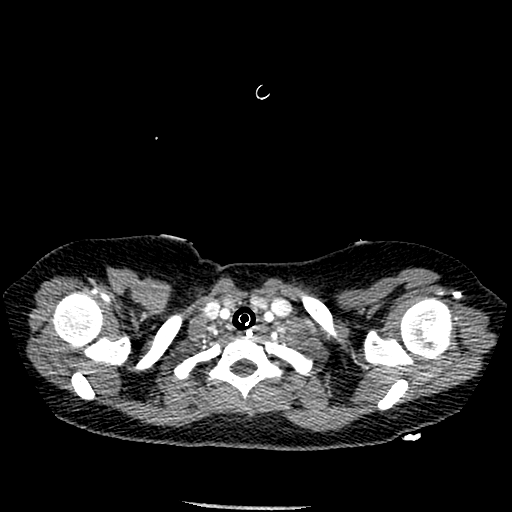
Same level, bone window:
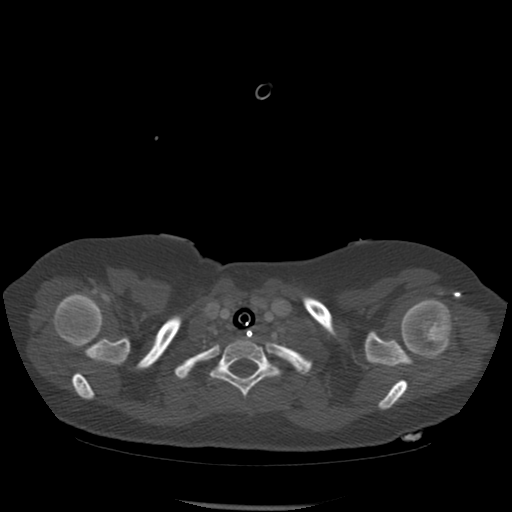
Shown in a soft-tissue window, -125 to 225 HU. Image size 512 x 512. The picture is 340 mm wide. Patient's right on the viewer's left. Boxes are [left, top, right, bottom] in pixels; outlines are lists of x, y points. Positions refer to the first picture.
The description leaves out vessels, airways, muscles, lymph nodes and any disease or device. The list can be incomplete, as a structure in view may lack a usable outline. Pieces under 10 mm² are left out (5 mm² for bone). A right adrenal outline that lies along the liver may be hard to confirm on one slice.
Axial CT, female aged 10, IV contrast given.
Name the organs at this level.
Spinal canal and esophagus.
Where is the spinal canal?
At [232, 360, 255, 376].
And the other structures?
- Esophagus: [239, 328, 260, 338]
- Bones: [54, 293, 102, 346]; outline 77,372 79,372 86,379 92,389 94,394 92,398 83,398 77,393 72,385 72,377; [84, 337, 130, 364]; outline 174,316 177,316 180,319 180,326 170,343 162,354 150,366 144,368 137,367 140,360 150,350 153,345 158,330 170,318; outline 216,344 219,345 220,351 214,357 211,357 206,360 197,361 190,369 187,375 182,379 180,379 175,374 174,370 185,360; outline 243,338 252,339 256,345 261,346 268,361 280,371 277,376 265,377 258,381 248,390 245,396 229,382 217,378 209,378 210,372 217,366 226,346 236,339 with a hole 241,357 250,359 258,367 250,376 245,378 241,378 229,370 229,366; outline 267,342 275,342 279,345 285,345 286,347 296,351 305,359 309,360 311,362 311,367 307,372 308,374 300,373 286,359 273,353 269,353 266,350 265,345; outline 305,297 318,300 328,309 331,315 332,327 334,332 333,333 330,333 326,330 307,311 304,306 303,300; [364, 332, 411, 366]; outline 402,379 407,382 407,388 405,392 390,407 384,409 380,408 378,406 379,401 386,395 391,387 398,380; [401, 299, 451, 357]
- Skin surface: outline 140,235 181,238 206,258 219,263 308,260 361,240 412,242 443,252 464,264 501,300 503,318 489,359 464,403 453,414 413,437 365,447 317,451 184,447 105,437 67,423 44,399 16,344 4,294 38,260 59,246 89,238